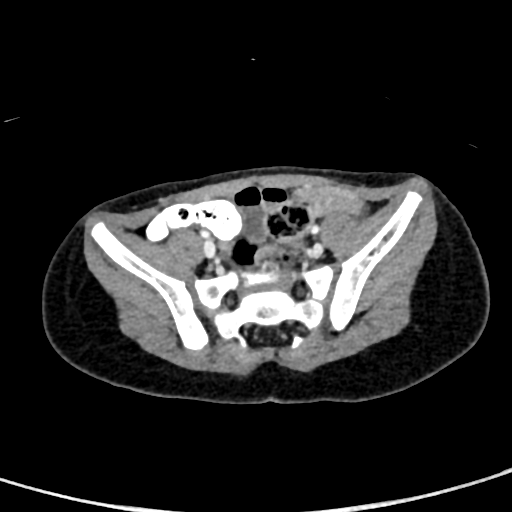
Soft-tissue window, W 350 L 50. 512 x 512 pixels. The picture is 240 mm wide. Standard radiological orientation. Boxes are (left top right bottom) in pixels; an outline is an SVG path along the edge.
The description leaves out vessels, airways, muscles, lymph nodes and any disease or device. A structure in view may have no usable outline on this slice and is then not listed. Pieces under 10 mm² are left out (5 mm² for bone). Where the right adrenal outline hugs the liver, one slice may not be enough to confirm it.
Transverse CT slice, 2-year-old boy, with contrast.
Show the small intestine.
Outline M254 184L276 186L290 191L288 199L263 215V233L255 239L241 234L230 239L218 238L208 230L194 225L171 230L161 211L179 202L196 203L228 198L237 190Z.
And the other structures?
Large intestine: (146 214 168 241); outline M318 185H335L351 190L370 204L371 211L364 216L333 211L316 220L309 228L303 249L291 266L265 259L240 269L230 266L221 258L217 245L219 240H233L237 236L253 241L261 238L265 232L264 219L269 211L287 202L295 189Z
Bones: outline M100 222L122 245L142 261L159 272L184 283L192 301L193 311L207 336V342L201 348L191 349L185 346L170 308L162 295L150 283L112 259L96 241L91 233L94 226Z; outline M231 272L236 275L237 284L233 288H229L222 295L219 304L216 307L210 308L205 305L200 300L195 287L196 280H207L217 278L220 276L227 275Z; outline M273 291L286 294L295 304L306 303L310 300L319 303L322 308L319 322L309 328L301 320L295 318H287L270 324L247 321L237 328V334L244 341V346L237 336L226 338L221 334L215 321L217 315L235 311L240 307L243 298L248 295Z; (244 274 272 284); (304 266 332 299); outline M408 192H415L421 199L406 228L372 268L349 320L341 329H336L330 318V308L336 284L342 272V264L377 234L396 212Z
Skin surface: outline M266 166H309L368 173L407 172L434 184L465 219L483 259L489 282V313L479 338L458 359L434 375L390 395L349 403L252 402L238 405L157 397L87 375L54 350L42 321L44 277L64 237L89 210L117 196L164 182Z